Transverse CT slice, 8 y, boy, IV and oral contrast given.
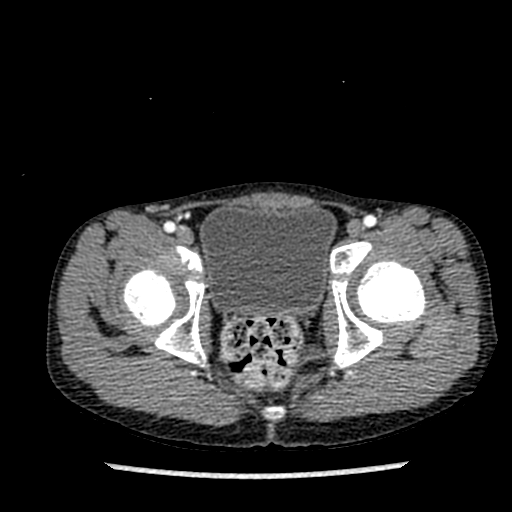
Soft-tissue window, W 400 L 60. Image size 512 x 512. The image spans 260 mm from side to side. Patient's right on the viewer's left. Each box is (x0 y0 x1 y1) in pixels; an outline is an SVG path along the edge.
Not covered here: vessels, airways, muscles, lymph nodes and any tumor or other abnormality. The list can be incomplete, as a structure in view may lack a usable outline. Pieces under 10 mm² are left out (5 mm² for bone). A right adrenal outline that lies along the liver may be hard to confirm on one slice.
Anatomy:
- Bladder: outline M227 206L263 210L321 206L335 217L338 229L329 251L326 288L314 315L300 318L274 311L225 315L215 310L200 240V224L205 216Z
- Rectum: outline M273 314L284 316L298 326L301 332V350L295 369L287 379L269 389L260 390L244 381L228 363L222 344V332L233 320Z
- Head of the right femur: (124 271 173 324)
- Head of the left femur: outline M380 263L398 264L415 275L422 293V306L416 316L401 320H385L374 317L363 308L359 300L362 278L372 266Z
- Remaining bones: outline M188 280L204 285L198 313L199 342L205 355L203 366L200 363L194 364L174 355L159 348L155 344V341L165 329L175 320L180 319L187 313L186 306L190 297L185 283Z; (177 246 202 271); (264 408 283 418); (330 242 371 274); outline M333 280L347 282L345 294L350 311L360 321L382 333L380 345L370 350L356 362L345 367H340L334 360L338 347L337 342L339 340V323L332 289Z
- Body surface (skin): outline M263 181L311 184L356 196L434 206L453 214L471 230L481 247L489 274L495 341L479 379L459 402L438 417L411 429L358 445L239 450L138 433L83 409L57 389L46 361L48 299L58 258L71 235L90 218L120 206Z